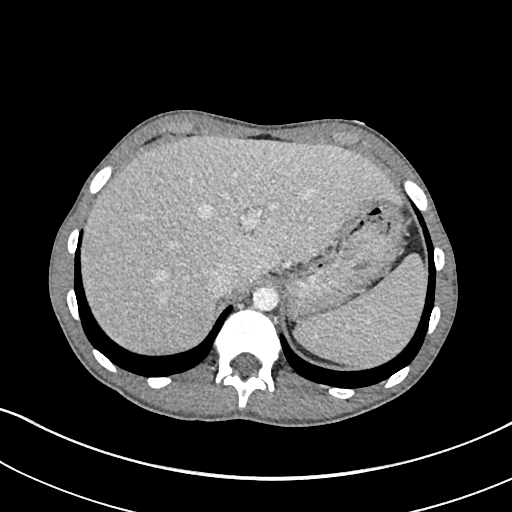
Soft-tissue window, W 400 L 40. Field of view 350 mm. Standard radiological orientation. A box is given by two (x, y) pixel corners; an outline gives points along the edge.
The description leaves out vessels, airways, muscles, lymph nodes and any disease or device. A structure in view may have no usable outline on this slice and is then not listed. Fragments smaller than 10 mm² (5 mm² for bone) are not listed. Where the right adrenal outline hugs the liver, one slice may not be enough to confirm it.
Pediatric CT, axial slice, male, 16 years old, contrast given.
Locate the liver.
Outline (200, 135) (342, 146) (377, 165) (397, 189) (403, 205) (386, 199) (370, 200) (316, 255) (296, 263) (278, 265) (246, 285) (222, 295) (216, 302) (207, 333) (195, 345) (163, 354) (135, 352) (107, 334) (88, 303) (81, 270) (82, 240) (88, 216) (105, 186) (140, 154) (168, 142).
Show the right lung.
Outline (77, 259) (83, 295) (93, 319) (112, 342) (133, 354) (172, 356) (187, 352) (206, 339) (221, 314) (227, 310) (207, 354) (188, 369) (156, 376) (141, 375) (111, 361) (92, 344) (82, 326) (74, 289).
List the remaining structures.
- Vertebral canal: (232, 352)-(258, 376)
- Left lung: outline (425, 231) (432, 247) (435, 286) (427, 330) (414, 357) (388, 377) (361, 387) (337, 387) (319, 383) (296, 372) (284, 354) (283, 339) (302, 360) (320, 368) (339, 372) (357, 372) (376, 368) (392, 360) (408, 345) (422, 317) (428, 291) (429, 250)
- Stomach: outline (376, 201) (395, 205) (403, 216) (404, 237) (397, 259) (374, 282) (343, 302) (292, 320) (286, 305) (287, 275) (323, 253) (365, 206)
- Spleen: outline (413, 253) (419, 256) (423, 268) (421, 310) (413, 333) (389, 359) (372, 365) (342, 363) (313, 353) (293, 336) (298, 322) (352, 301)
- Bone: (67, 290)-(77, 319); (68, 230)-(77, 253); outline (106, 167) (110, 169) (110, 175) (106, 182) (96, 192) (93, 193) (90, 190) (92, 180) (98, 172); (93, 350)-(115, 371); (148, 378)-(170, 388); outline (242, 310) (253, 310) (265, 316) (273, 325) (279, 344) (277, 357) (270, 368) (273, 390) (270, 391) (265, 382) (264, 389) (257, 388) (249, 394) (243, 407) (239, 405) (238, 392) (232, 385) (225, 384) (223, 378) (216, 381) (220, 358) (216, 339) (226, 321) with a hole (242, 351) (249, 351) (262, 362) (258, 376) (251, 377) (246, 382) (236, 375) (233, 377) (229, 375) (231, 372) (229, 361); (329, 388)-(353, 398); outline (406, 367) (409, 369) (408, 372) (400, 382) (389, 387) (385, 386) (392, 375); outline (407, 181) (415, 184) (423, 192) (426, 199) (425, 209) (420, 209) (409, 196) (405, 188) (405, 183); (429, 307)-(440, 332); (434, 248)-(444, 269)
- Body surface (skin): outline (174, 110) (197, 110) (254, 124) (290, 125) (332, 118) (352, 120) (382, 135) (405, 157) (433, 202) (453, 253) (457, 280) (457, 302) (449, 331) (432, 362) (408, 389) (373, 409) (321, 425) (288, 427) (247, 419) (200, 421) (169, 417) (141, 407) (101, 382) (83, 365) (62, 330) (50, 298) (48, 274) (56, 235) (86, 180) (118, 142) (145, 120)